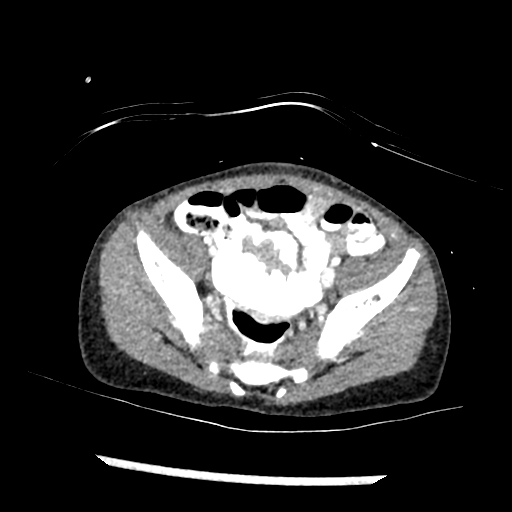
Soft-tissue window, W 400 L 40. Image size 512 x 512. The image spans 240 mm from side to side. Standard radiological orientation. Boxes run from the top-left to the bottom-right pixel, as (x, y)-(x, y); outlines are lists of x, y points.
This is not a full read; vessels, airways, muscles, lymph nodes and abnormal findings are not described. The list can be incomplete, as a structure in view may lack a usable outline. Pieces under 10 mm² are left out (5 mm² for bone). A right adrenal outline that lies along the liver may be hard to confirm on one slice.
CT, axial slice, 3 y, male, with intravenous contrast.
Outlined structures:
| Organ or tissue | Where |
|---|---|
| Small intestine | outline (280, 183) (363, 207) (386, 238) (385, 246) (372, 254) (332, 255) (319, 274) (324, 294) (307, 309) (304, 307) (299, 271) (292, 268) (287, 274) (279, 266) (269, 270) (255, 251) (244, 250) (240, 228) (223, 207) (226, 193) (230, 190); 23.2 cm² |
| Large intestine | outline (209, 188) (224, 192) (222, 209) (240, 232) (243, 252) (253, 252) (257, 261) (266, 265) (267, 272) (278, 268) (286, 276) (292, 270) (299, 274) (303, 311) (295, 314) (293, 328) (272, 362) (250, 359) (225, 315) (223, 296) (211, 278) (211, 261) (218, 252) (213, 238) (208, 233) (188, 233) (172, 220) (172, 211) (179, 202); 21.1 cm² |
| Bones | outline (141, 230) (167, 257) (175, 270) (184, 278) (191, 280) (195, 286) (202, 303) (203, 319) (197, 338) (192, 343) (186, 340) (179, 321) (165, 304) (145, 272) (136, 240); (230, 361)-(307, 384); (230, 382)-(244, 395); (278, 390)-(283, 395); outline (411, 248) (420, 256) (393, 301) (365, 323) (333, 357) (322, 357) (319, 339) (328, 314) (340, 300) (351, 298) (387, 277) (401, 263) (408, 249) |
| Skin surface | outline (259, 162) (300, 164) (325, 171) (394, 212) (430, 246) (439, 263) (447, 292) (450, 338) (441, 378) (427, 397) (409, 404) (327, 417) (282, 417) (196, 405) (117, 389) (102, 383) (89, 372) (79, 347) (79, 294) (86, 263) (107, 224) (129, 205) (158, 191) (228, 168) |